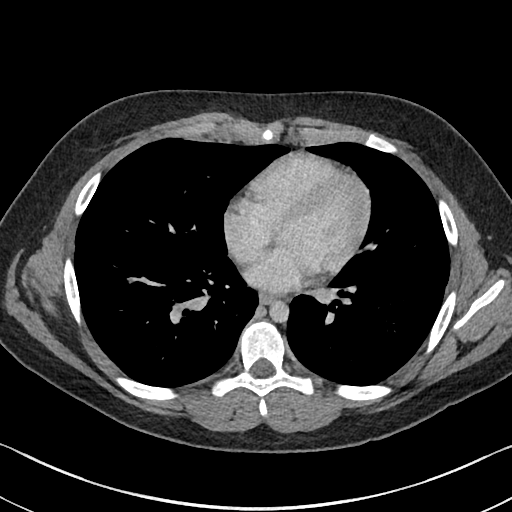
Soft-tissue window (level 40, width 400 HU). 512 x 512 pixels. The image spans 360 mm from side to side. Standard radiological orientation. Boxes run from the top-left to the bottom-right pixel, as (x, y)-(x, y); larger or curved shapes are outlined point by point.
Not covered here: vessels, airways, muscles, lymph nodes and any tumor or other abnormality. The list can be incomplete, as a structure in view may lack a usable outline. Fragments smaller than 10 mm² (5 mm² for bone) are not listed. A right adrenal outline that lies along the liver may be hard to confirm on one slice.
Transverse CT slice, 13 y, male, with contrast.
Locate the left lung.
Outline (340, 142) (360, 144) (390, 154) (421, 179) (437, 207) (449, 255) (447, 282) (427, 334) (400, 367) (368, 385) (341, 383) (313, 371) (296, 356) (288, 342) (292, 301) (302, 294) (326, 307) (332, 305) (336, 310) (337, 304) (350, 306) (358, 286) (354, 283) (334, 287) (331, 282) (356, 255) (372, 252) (378, 246) (373, 240) (363, 244) (372, 215) (369, 187) (348, 163) (312, 150) (316, 146) with a hole (328, 309) (335, 311) (336, 317) (325, 326) (323, 318) with a hole (385, 319) (388, 321) (395, 321) (396, 323) (388, 329) (384, 321).
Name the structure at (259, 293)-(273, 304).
Esophagus.
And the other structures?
- Spinal canal: outline (259, 358) (263, 358) (271, 363) (275, 372) (273, 375) (258, 378) (251, 374) (250, 370)
- Right lung: outline (168, 138) (249, 147) (270, 144) (273, 146) (273, 158) (229, 198) (223, 212) (226, 255) (245, 286) (257, 295) (253, 314) (220, 367) (189, 383) (164, 387) (131, 377) (94, 338) (80, 302) (74, 253) (78, 226) (104, 177) (129, 154) with a hole (168, 222) (176, 230) (175, 234) (167, 230) with a hole (130, 275) (144, 275) (166, 285) (158, 288) (140, 282) (129, 284) (125, 279) with a hole (203, 287) (212, 295) (207, 305) (199, 312) (184, 311) (185, 317) (174, 325) (169, 320) (171, 300) (184, 301) (201, 295)
- Heart: outline (298, 150) (343, 164) (356, 174) (369, 196) (368, 222) (354, 254) (323, 287) (305, 288) (293, 293) (263, 291) (248, 284) (229, 256) (225, 216) (230, 202) (240, 190) (270, 164)
- Skeleton: outline (68, 260) (73, 269) (77, 285) (77, 292) (79, 297) (79, 321) (76, 319) (72, 312) (65, 290) (64, 269) (66, 262); outline (97, 174) (99, 174) (99, 178) (93, 194) (85, 208) (80, 213) (77, 213) (75, 210) (75, 206) (80, 192) (85, 185); outline (119, 378) (130, 380) (146, 386) (168, 389) (172, 393) (173, 397) (168, 399) (149, 399) (137, 396) (124, 388) (119, 383); outline (259, 322) (265, 322) (273, 326) (282, 340) (281, 369) (291, 377) (309, 379) (311, 393) (305, 393) (286, 385) (275, 387) (262, 396) (241, 385) (226, 391) (222, 395) (213, 393) (220, 382) (235, 378) (245, 372) (254, 379) (267, 379) (276, 374) (276, 367) (262, 355) (247, 369) (244, 366) (242, 336) (250, 326); (259, 400)-(266, 414); (263, 130)-(272, 139); outline (342, 386) (382, 386) (387, 388) (389, 391) (376, 398) (367, 400) (354, 400) (347, 398) (339, 393) (339, 389); outline (371, 135) (386, 142) (395, 149) (393, 151) (385, 151) (368, 145) (366, 143); outline (452, 293) (455, 295) (455, 302) (448, 324) (437, 343) (428, 351) (431, 331) (434, 323) (442, 306); outline (441, 202) (443, 202) (448, 207) (455, 223) (457, 230) (457, 240) (454, 244) (448, 239) (444, 230) (440, 214); outline (500, 280) (503, 281) (503, 286) (496, 296) (490, 302) (476, 310) (462, 325) (455, 328) (455, 324) (468, 312) (471, 305)
- Outer skin contour: outline (156, 90) (223, 90) (257, 94) (328, 90) (373, 92) (414, 102) (448, 122) (475, 149) (511, 197) (510, 377) (382, 439) (322, 451) (246, 453) (185, 445) (138, 431) (72, 397) (25, 367) (0, 345) (1, 215) (52, 147) (80, 120) (120, 98)